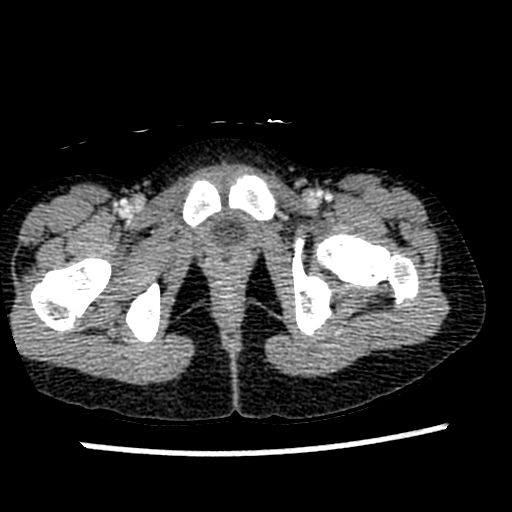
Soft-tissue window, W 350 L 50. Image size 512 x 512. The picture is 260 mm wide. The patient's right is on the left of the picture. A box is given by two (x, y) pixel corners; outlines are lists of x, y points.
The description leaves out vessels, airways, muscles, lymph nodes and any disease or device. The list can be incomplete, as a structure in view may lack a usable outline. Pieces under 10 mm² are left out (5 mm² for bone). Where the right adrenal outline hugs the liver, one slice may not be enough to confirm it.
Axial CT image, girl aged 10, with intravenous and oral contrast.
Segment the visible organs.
| Organ or tissue | Where |
|---|---|
| Urinary bladder | outline (228, 211) (240, 212) (249, 217) (257, 228) (257, 240) (254, 248) (247, 255) (236, 260) (221, 261) (209, 256) (204, 251) (201, 243) (201, 229) (209, 217) |
| Rectum | outline (226, 288) (235, 288) (239, 290) (242, 295) (242, 309) (239, 322) (233, 329) (227, 329) (222, 327) (218, 321) (215, 311) (216, 295) |
| Uterus and cervix | outline (242, 262) (247, 262) (250, 266) (250, 270) (247, 278) (240, 284) (218, 286) (214, 285) (208, 278) (207, 269) (210, 266) (216, 265) (221, 267) (228, 267) |
| Right proximal femur | outline (89, 258) (98, 258) (107, 262) (110, 266) (109, 277) (84, 310) (77, 314) (71, 328) (60, 332) (50, 327) (37, 314) (32, 303) (32, 292) (49, 272) (68, 268) |
| Left proximal femur | outline (337, 234) (359, 238) (385, 249) (390, 255) (408, 258) (417, 276) (416, 294) (405, 297) (397, 303) (395, 291) (387, 277) (374, 285) (360, 285) (342, 279) (316, 256) (321, 242) |
| Other bones | outline (153, 284) (156, 284) (159, 288) (160, 301) (158, 328) (150, 341) (141, 341) (134, 335) (126, 321) (126, 316) (132, 303); outline (198, 181) (208, 182) (216, 189) (217, 194) (219, 196) (220, 208) (219, 210) (207, 215) (200, 222) (192, 226) (184, 219) (183, 212) (184, 205) (188, 196) (192, 188); outline (247, 175) (259, 178) (265, 184) (271, 195) (273, 201) (273, 213) (270, 218) (257, 219) (243, 208) (230, 206) (230, 189) (238, 179); outline (299, 239) (303, 242) (300, 258) (304, 273) (308, 277) (315, 276) (321, 279) (331, 291) (329, 297) (329, 309) (331, 313) (310, 335) (303, 332) (298, 327) (296, 321) (292, 263) (296, 253) (296, 243) |
| Outer skin contour | outline (216, 137) (254, 140) (307, 166) (364, 166) (389, 170) (428, 189) (459, 229) (481, 278) (485, 317) (477, 335) (415, 383) (354, 411) (317, 420) (231, 417) (183, 423) (72, 407) (46, 397) (22, 359) (1, 299) (1, 216) (24, 192) (47, 180) (91, 173) (134, 178) (149, 172) (183, 147) |